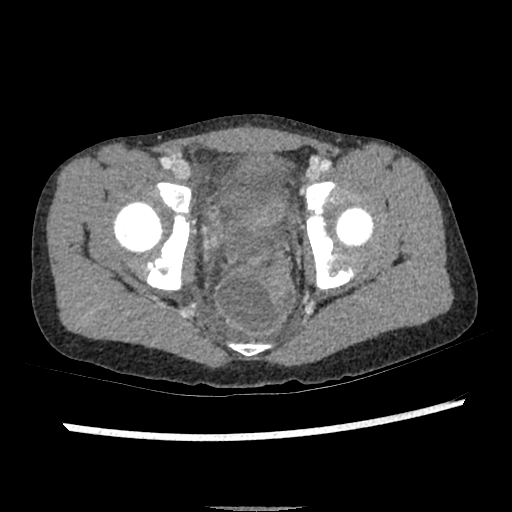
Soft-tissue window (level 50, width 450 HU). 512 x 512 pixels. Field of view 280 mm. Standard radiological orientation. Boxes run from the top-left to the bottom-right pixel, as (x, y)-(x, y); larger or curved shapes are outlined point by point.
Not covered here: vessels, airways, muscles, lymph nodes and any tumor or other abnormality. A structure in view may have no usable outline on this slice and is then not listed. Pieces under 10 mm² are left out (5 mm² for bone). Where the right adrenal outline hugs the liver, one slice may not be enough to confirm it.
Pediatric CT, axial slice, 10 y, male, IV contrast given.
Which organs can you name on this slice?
Large intestine, rectum, right femoral head and left femoral head.
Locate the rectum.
Outline (267, 246) (279, 248) (287, 259) (294, 286) (294, 302) (289, 318) (280, 330) (270, 335) (250, 336) (232, 328) (218, 316) (212, 296) (216, 284) (229, 268).
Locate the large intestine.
Outline (277, 198) (281, 198) (285, 203) (287, 210) (285, 220) (271, 238) (248, 254) (242, 255) (239, 246) (239, 228) (242, 220) (254, 210).
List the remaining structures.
- Right femoral head: (114, 202)-(162, 252)
- Left femoral head: (337, 208)-(372, 246)
- Other bones: outline (160, 182) (182, 185) (190, 190) (188, 211) (178, 213) (185, 218) (190, 230) (182, 260) (180, 286) (173, 290) (154, 287) (147, 282) (150, 271) (147, 265) (149, 262) (153, 263) (161, 256) (161, 248) (171, 235) (174, 218) (178, 214) (164, 202) (160, 195) (157, 186); (229, 343)-(270, 355); outline (322, 182) (332, 182) (334, 184) (322, 205) (323, 211) (320, 214) (325, 223) (323, 227) (325, 233) (333, 242) (331, 254) (335, 254) (338, 259) (343, 260) (353, 272) (353, 275) (345, 283) (324, 289) (320, 288) (316, 282) (314, 255) (306, 228) (307, 220) (315, 214) (313, 210) (308, 209) (306, 189) (314, 183)
- Outer skin contour: outline (241, 114) (279, 116) (335, 132) (384, 140) (407, 150) (425, 163) (449, 198) (473, 270) (477, 307) (469, 327) (445, 345) (372, 372) (324, 383) (288, 383) (248, 389) (181, 385) (122, 375) (72, 359) (55, 349) (38, 325) (31, 298) (34, 217) (50, 176) (76, 153) (105, 140)